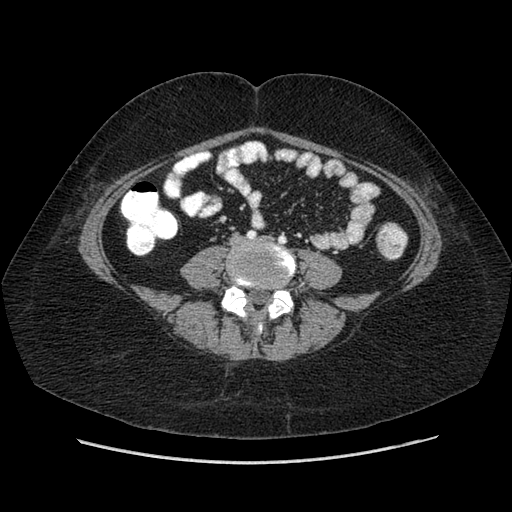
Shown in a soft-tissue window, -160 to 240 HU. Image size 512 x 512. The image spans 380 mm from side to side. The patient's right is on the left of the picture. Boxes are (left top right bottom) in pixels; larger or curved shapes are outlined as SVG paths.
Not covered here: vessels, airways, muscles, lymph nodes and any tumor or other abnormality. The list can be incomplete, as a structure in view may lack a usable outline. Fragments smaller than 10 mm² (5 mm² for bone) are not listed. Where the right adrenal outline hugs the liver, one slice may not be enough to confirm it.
Transverse CT slice, 13-year-old female, with intravenous and oral contrast.
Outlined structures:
| Structure | Location |
|---|---|
| Small intestine | outline M199 151H210L212 156L184 175L180 193L183 196L199 191L207 194H218L223 200L222 207L219 212L210 217L186 215L180 201L177 199L171 200L164 193L165 178L174 163L189 154Z; outline M252 139L261 142L269 155L277 148H293L300 154L304 151L314 152L322 164L337 158L347 170L355 172L360 182L371 181L378 185L381 192L370 200L375 209L365 227L362 240L342 250L332 247L319 250L313 247L309 239L311 236L346 230L351 216V193L339 185L338 176L330 178L323 171L312 178L304 168L287 160H262L239 166L251 188L262 193L259 212L265 226L261 230L253 229L249 202L217 171L222 151Z |
| Large intestine | outline M141 180H151L157 184L160 191L161 205L172 212L178 222L177 233L172 238L157 239L152 249L143 255L134 253L127 245L128 223L120 208L125 192L134 183Z; outline M386 220L395 222L401 226L407 234V244L403 253L398 258H387L383 256L379 253L374 244V231L377 225Z |
| Bones | outline M232 287L241 290L244 294L243 296L246 302L243 307V310L245 314L242 316L226 309L222 304L226 290Z; (237 278 249 285); (259 325 261 330); outline M281 290L288 293L292 305L288 311L281 313L275 317H271L268 307L273 303L275 299L274 294L277 291Z; outline M275 247L279 248L280 252H286L293 259L294 269L291 274L288 268L281 263L284 259L278 255L279 252L275 249Z |
| Skin surface | outline M198 72H224L253 83L286 74L342 78L388 100L424 133L476 202L511 258L510 292L499 332L481 375L471 387L418 413L359 431L295 439L240 441L234 438L189 437L134 427L51 395L36 384L20 354L8 318L1 292L4 272L54 188L99 128L142 92L173 78Z |